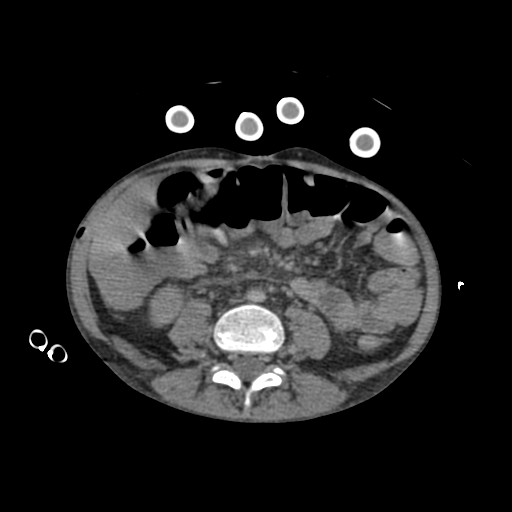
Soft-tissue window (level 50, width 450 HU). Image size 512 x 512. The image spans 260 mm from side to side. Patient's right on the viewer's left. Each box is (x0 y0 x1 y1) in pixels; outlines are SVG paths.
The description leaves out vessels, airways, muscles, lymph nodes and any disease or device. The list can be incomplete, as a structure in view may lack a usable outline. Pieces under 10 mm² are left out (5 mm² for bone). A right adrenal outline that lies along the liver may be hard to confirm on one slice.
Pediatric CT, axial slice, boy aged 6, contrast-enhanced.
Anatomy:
Liver at outline M153 174H159V178L153 198L147 209L146 222L139 232L116 249L98 254L89 253L88 249L94 232L112 204L133 183Z. The small intestine is at outline M202 228L209 229L211 237L208 243L215 246L217 249L214 263H206V273L203 274L188 278L171 276L170 271L180 245L187 240L199 238L202 233Z; outline M314 219L334 220L333 227L329 235L326 237L318 238L305 245H292L286 248L280 247L270 237V229L276 224H283L292 229H299L305 223Z; outline M394 215L401 216L411 227L419 255V286L422 291L419 310L408 325L395 323L384 334L354 328L336 332L313 303L295 293L290 282L296 277L318 278L344 290L356 304L364 299L376 300L378 293L368 286L370 276L378 270L396 268L400 264L381 257L371 243L361 247L354 244L360 234L378 228Z. Large intestine: outline M252 163L284 164L346 178L385 196L398 211L366 229L336 217L322 216L309 218L296 227L282 219L239 238L219 237L208 224L200 222L196 226L199 234L180 242L168 273L143 301L120 311L102 298L92 278L93 263L120 251L140 233L154 205L160 181L165 176L203 167Z; outline M364 333L377 334L382 337L386 336L387 339L382 344L373 349L361 351L357 348L356 343L358 337Z. Right kidney at outline M165 286L177 287L181 291L182 303L179 311L174 318L163 325H156L152 322L150 303L152 297Z. The bones are at (212 370 240 388); outline M248 305L258 306L267 310L278 320L281 327L282 340L276 349L272 351L224 349L216 342L214 338L217 331L216 325L221 318L235 308Z; (245 393 249 406); (251 372 282 390). Skin surface at outline M187 147L232 148L250 156L271 155L291 148L312 150L352 170L376 190L398 199L413 213L435 252L441 299L437 320L427 343L394 381L372 397L328 415L292 422H237L195 415L152 399L129 386L99 358L83 338L70 310L66 290L70 247L90 207L113 183L148 162Z.